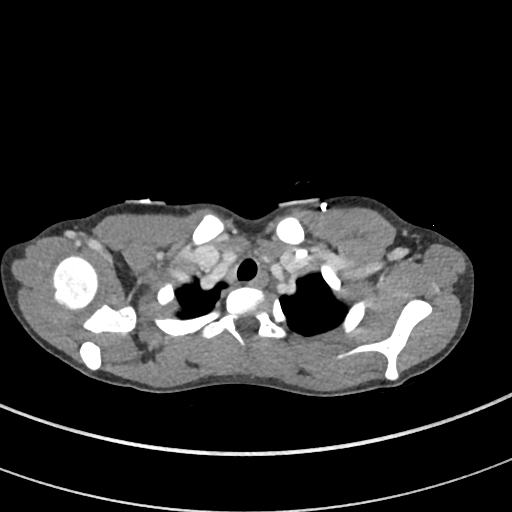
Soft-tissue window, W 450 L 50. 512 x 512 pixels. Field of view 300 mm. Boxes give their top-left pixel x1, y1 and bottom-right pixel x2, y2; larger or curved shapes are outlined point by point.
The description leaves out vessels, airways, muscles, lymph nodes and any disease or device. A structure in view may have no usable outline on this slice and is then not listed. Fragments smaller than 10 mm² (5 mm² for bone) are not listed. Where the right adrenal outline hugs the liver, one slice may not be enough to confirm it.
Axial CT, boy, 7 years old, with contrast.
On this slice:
[{"structure": "spinal canal", "location": ["outline [244, 316, 250, 316, 257, 321, 258, 327, 253, 333, 243, 333, 238, 329, 237, 322, 240, 318]"]},
{"structure": "right lung", "location": ["outline [196, 281, 203, 291, 211, 290, 219, 284, 222, 284, 223, 286, 219, 290, 219, 296, 215, 303, 206, 313, 194, 316, 182, 316, 182, 307, 178, 301, 176, 291, 184, 285, 193, 284]"], "area": "3.7 cm²"},
{"structure": "left lung", "location": ["outline [311, 274, 319, 274, 321, 276, 331, 294, 343, 305, 346, 312, 343, 319, 336, 326, 319, 333, 304, 335, 290, 328, 286, 315, 282, 310, 280, 299, 283, 296, 293, 295, 297, 289, 297, 281]"], "area": "9.2 cm²"},
{"structure": "esophagus", "location": ["x1=253 y1=272 x2=268 y2=286"]},
{"structure": "bones", "location": ["outline [70, 257, 78, 257, 86, 261, 93, 268, 96, 275, 97, 287, 95, 292, 89, 302, 82, 307, 70, 308, 64, 303, 58, 301, 55, 297, 56, 288, 54, 286, 54, 273, 59, 264]", "outline [88, 341, 96, 345, 100, 350, 100, 365, 95, 369, 88, 367, 80, 355, 80, 348, 82, 344]", "outline [104, 305, 115, 311, 118, 311, 124, 307, 130, 307, 135, 313, 134, 326, 129, 331, 124, 333, 110, 331, 102, 331, 96, 333, 84, 327, 85, 322]", "outline [239, 288, 254, 288, 259, 290, 263, 298, 252, 309, 238, 313, 233, 319, 234, 328, 242, 342, 226, 328, 214, 336, 205, 337, 203, 331, 208, 325, 207, 323, 195, 331, 176, 336, 165, 332, 156, 323, 156, 320, 159, 319, 191, 320, 213, 312, 218, 315, 212, 321, 217, 322, 229, 313, 226, 307, 228, 295]", "x1=157 y1=284 x2=173 y2=304", "outline [207, 215, 212, 215, 216, 217, 222, 223, 223, 229, 212, 239, 205, 240, 197, 244, 193, 240, 194, 230]", "outline [262, 312, 266, 313, 269, 319, 282, 329, 284, 335, 280, 337, 274, 337, 262, 336, 259, 334, 260, 321, 256, 316]", "x1=273 y1=300 x2=284 y2=321", "outline [289, 217, 295, 218, 304, 232, 303, 239, 297, 244, 290, 244, 281, 240, 276, 232, 278, 224, 282, 220]", "x1=322 y1=265 x2=340 y2=290", "outline [360, 302, 363, 302, 364, 304, 363, 316, 357, 325, 348, 332, 346, 331, 344, 326, 346, 317, 352, 307]", "outline [413, 300, 424, 301, 429, 304, 432, 309, 428, 315, 412, 328, 405, 345, 396, 356, 395, 365, 397, 376, 394, 379, 390, 379, 385, 375, 388, 359, 381, 352, 370, 350, 349, 353, 359, 346, 377, 343, 387, 339, 392, 334, 402, 310]"]},
{"structure": "skin surface", "location": ["outline [347, 195, 374, 199, 405, 220, 444, 236, 463, 251, 473, 271, 471, 313, 460, 339, 435, 366, 397, 387, 314, 397, 242, 383, 166, 394, 112, 385, 77, 371, 43, 348, 21, 325, 1, 294, 1, 253, 54, 224, 87, 216, 120, 202, 150, 199, 173, 204, 211, 203, 243, 216, 256, 217, 296, 200]"]}]